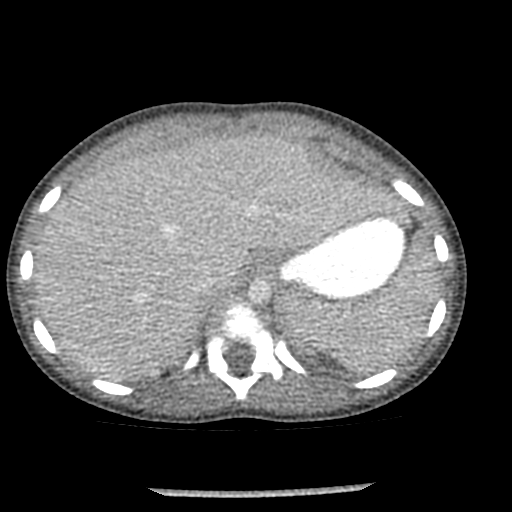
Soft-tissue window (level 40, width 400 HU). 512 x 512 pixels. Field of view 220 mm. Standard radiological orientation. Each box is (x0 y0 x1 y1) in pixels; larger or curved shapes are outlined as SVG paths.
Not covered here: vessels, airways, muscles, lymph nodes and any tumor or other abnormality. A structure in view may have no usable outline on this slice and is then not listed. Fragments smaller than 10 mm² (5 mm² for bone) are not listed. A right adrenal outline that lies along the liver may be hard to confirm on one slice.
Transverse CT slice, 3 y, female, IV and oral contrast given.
Anatomy:
Spinal canal: (223 341 254 371). Liver at outline M248 132L287 138L304 148L313 162L327 172L392 196L406 210L409 225L378 211L343 223L296 247H255L243 282L237 287L217 289L209 294L191 346L166 370L145 381L116 382L81 367L66 354L50 332L35 285L34 264L38 244L56 207L76 184L116 162L155 150Z; 92.1 cm². Spleen: outline M417 228L425 232L431 245L437 292L418 339L395 364L372 373L357 372L278 327L273 307V296L278 289L299 290L327 303L366 298L393 280Z; 20.9 cm². Stomach: outline M374 214H385L402 226L405 247L390 279L370 293L341 301L325 299L297 284L277 279L266 263L268 257L297 250L346 224Z; 14.2 cm². Bones: (20 251 32 279); (34 320 56 352); (39 186 60 211); (93 379 131 394); (185 353 197 368); outline M239 304L254 314L253 317L257 319L261 328L269 334L273 347L275 348L282 341L290 355L304 371L293 370L274 353L273 356L281 367L280 377L275 379L270 372L261 371L242 399L237 398L234 390L210 371L208 364V344L213 338L218 337L223 340L221 356L227 366L226 373L240 380L254 373L251 366L255 359V346L247 336L231 337L227 335L229 332L223 329L226 321L232 316L227 313L228 310Z; (356 369 395 388); (393 180 423 205); (427 300 445 335); (434 235 448 261). Skin surface: outline M266 101L308 104L357 122L405 156L439 194L459 233L466 265L461 319L441 361L417 386L386 405L352 417L304 423L254 419L209 423L145 421L105 411L61 388L38 367L24 347L3 285V268L12 235L20 212L35 186L58 160L87 136L137 110L174 102Z.